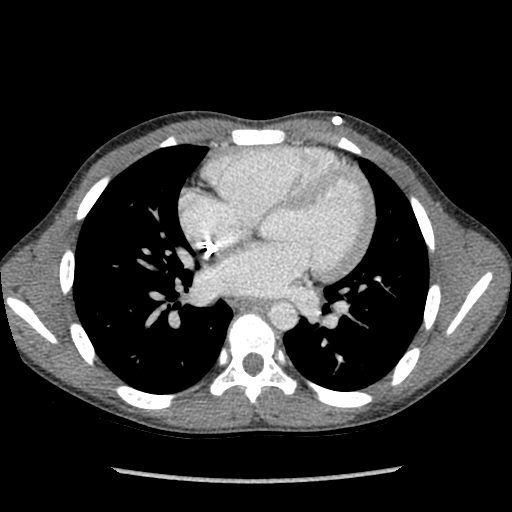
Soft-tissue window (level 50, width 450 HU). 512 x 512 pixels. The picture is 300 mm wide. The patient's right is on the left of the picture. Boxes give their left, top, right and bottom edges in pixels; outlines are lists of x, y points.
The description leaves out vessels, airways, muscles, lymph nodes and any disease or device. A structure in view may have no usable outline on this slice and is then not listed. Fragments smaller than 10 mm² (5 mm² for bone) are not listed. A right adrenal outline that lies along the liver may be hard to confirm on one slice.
Axial CT image, boy, 12 years old, with intravenous and oral contrast.
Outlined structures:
[{"structure": "spinal canal", "location": ["outline (250, 353) (259, 354) (263, 359) (262, 369) (257, 374) (250, 374) (243, 367) (244, 357)"]},
{"structure": "right lung", "location": ["outline (173, 146) (198, 146) (206, 150) (183, 181) (177, 195) (177, 221) (185, 244) (178, 242) (163, 251) (165, 257) (176, 257) (183, 269) (190, 273) (191, 280) (185, 284) (178, 275) (173, 278) (176, 292) (173, 299) (156, 289) (148, 290) (147, 296) (156, 305) (143, 321) (143, 328) (148, 330) (164, 314) (168, 326) (178, 330) (182, 325) (180, 311) (185, 306) (214, 308) (220, 301) (229, 308) (231, 317) (217, 356) (195, 382) (169, 393) (153, 393) (124, 380) (96, 351) (80, 320) (74, 299) (76, 248) (88, 214) (109, 184) (139, 160) with a hole (147, 205) (158, 207) (159, 223) (148, 212) with a hole (162, 228) (167, 233) (166, 240) (158, 235) with a hole (142, 246) (148, 247) (153, 254) (144, 256) (140, 250) with a hole (136, 257) (169, 272) (150, 272) (135, 261) with a hole (132, 353) (140, 358) (141, 373) (135, 360) (128, 358)"], "area": "77.4 cm²"},
{"structure": "left lung", "location": ["outline (361, 160) (367, 160) (383, 172) (407, 200) (425, 245) (427, 292) (421, 321) (395, 364) (363, 387) (332, 389) (309, 379) (297, 368) (288, 354) (284, 336) (302, 320) (312, 326) (314, 332) (321, 328) (334, 330) (344, 317) (366, 330) (370, 327) (350, 311) (352, 302) (347, 295) (350, 286) (340, 287) (337, 290) (339, 298) (333, 301) (324, 294) (327, 287) (345, 278) (364, 258) (378, 221) (376, 197) (360, 166) with a hole (377, 273) (392, 287) (396, 299) (371, 279) with a hole (360, 282) (368, 287) (358, 293) (356, 289) with a hole (323, 335) (332, 341) (325, 348) (319, 345) with a hole (334, 351) (340, 353) (346, 363) (333, 375)"], "area": "50.5 cm²"},
{"structure": "heart", "location": ["outline (276, 146) (328, 148) (359, 168) (369, 186) (374, 205) (373, 229) (365, 252) (345, 274) (316, 287) (320, 306) (312, 314) (301, 312) (290, 300) (256, 296) (218, 297) (206, 305) (194, 304) (189, 291) (201, 268) (201, 260) (189, 243) (178, 216) (182, 189) (199, 167) (218, 151)"], "area": "88.4 cm²"},
{"structure": "esophagus", "location": ["outline (246, 299) (265, 301) (268, 302) (269, 305) (265, 312) (252, 309) (238, 310) (235, 308) (234, 303) (236, 301)"], "area": "1.3 cm²"},
{"structure": "bones", "location": ["outline (10, 298) (19, 300) (28, 306) (44, 327) (52, 334) (54, 337) (54, 341) (50, 341) (44, 337) (17, 314) (8, 303) (8, 300)", "outline (68, 252) (73, 257) (73, 279) (69, 288) (66, 291) (64, 291) (60, 284) (60, 264) (64, 255)", "outline (74, 325) (78, 325) (82, 328) (91, 343) (93, 348) (93, 355) (91, 361) (89, 362) (83, 358) (74, 343) (72, 338) (72, 327)", "outline (103, 179) (106, 180) (106, 184) (89, 210) (82, 217) (78, 216) (78, 208) (86, 194) (95, 184)", "outline (125, 386) (148, 394) (167, 396) (169, 398) (168, 404) (160, 409) (148, 409) (132, 405) (126, 401) (118, 391)", "left=163, top=138, right=174, bottom=145", "outline (246, 314) (258, 316) (271, 329) (274, 337) (271, 356) (281, 371) (295, 383) (295, 388) (291, 393) (286, 393) (274, 385) (266, 385) (261, 388) (252, 401) (241, 385) (232, 385) (219, 395) (211, 391) (212, 384) (226, 370) (232, 359) (229, 339) (232, 326) (238, 318) with a hole (250, 352) (258, 353) (264, 361) (263, 369) (255, 376) (246, 373) (241, 364) (244, 356)", "left=220, top=352, right=226, bottom=362", "outline (236, 130) (278, 130) (283, 134) (283, 138) (277, 143) (258, 143) (252, 145) (240, 145) (234, 141) (232, 136) (233, 132)", "outline (314, 386) (320, 386) (328, 390) (337, 392) (360, 392) (367, 395) (369, 397) (369, 400) (366, 403) (355, 407) (339, 407) (330, 405) (321, 400)", "left=339, top=138, right=359, bottom=152", "outline (413, 349) (415, 349) (418, 352) (417, 360) (413, 368) (400, 382) (395, 383) (394, 373) (398, 363) (409, 351)", "outline (414, 199) (420, 204) (424, 210) (431, 225) (433, 231) (432, 247) (427, 243) (424, 238) (416, 218) (412, 206) (412, 201)", "outline (434, 286) (437, 287) (439, 290) (439, 306) (433, 322) (429, 326) (427, 326) (424, 318) (424, 311) (428, 293) (430, 289)", "outline (488, 273) (491, 275) (491, 278) (487, 286) (455, 328) (451, 332) (449, 332) (448, 328) (462, 307) (468, 294) (480, 279)"]},
{"structure": "skin surface", "location": ["outline (189, 110) (252, 119) (311, 110) (341, 112) (372, 124) (398, 141) (455, 204) (488, 228) (510, 250) (510, 299) (489, 340) (457, 372) (403, 411) (373, 423) (321, 432) (204, 435) (153, 429) (102, 411) (36, 373) (18, 350) (1, 299) (1, 255) (43, 218) (81, 165) (104, 143) (146, 120)"]}]